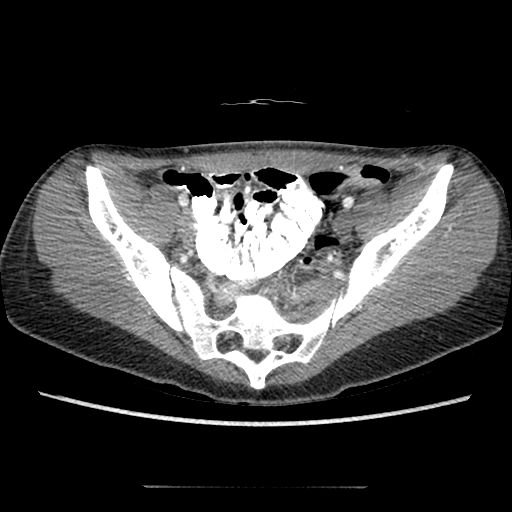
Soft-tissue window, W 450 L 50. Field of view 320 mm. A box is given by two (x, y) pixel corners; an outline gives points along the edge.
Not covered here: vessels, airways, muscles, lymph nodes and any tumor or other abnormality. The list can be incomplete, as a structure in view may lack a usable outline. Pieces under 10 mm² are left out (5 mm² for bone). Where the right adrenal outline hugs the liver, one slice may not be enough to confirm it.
Axial CT image, 15-year-old female, IV and oral contrast given.
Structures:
| Organ or tissue | Where |
|---|---|
| Small intestine | outline (264, 166) (275, 166) (302, 176) (309, 190) (323, 204) (323, 214) (302, 248) (276, 271) (238, 278) (219, 275) (204, 264) (196, 251) (197, 222) (191, 195) (163, 185) (160, 174) (167, 168) (181, 172) (233, 172) |
| Uterus and cervix | (235, 279)-(260, 288) |
| Large intestine | outline (362, 162) (374, 162) (388, 167) (394, 180) (384, 186) (364, 187) (345, 192) (338, 199) (330, 220) (331, 227) (341, 246) (325, 253) (316, 264) (312, 275) (296, 272) (290, 265) (319, 229) (327, 208) (324, 201) (311, 189) (307, 180) (308, 173) (318, 170) (346, 170) |
| Bones | outline (445, 165) (451, 166) (452, 173) (437, 223) (402, 257) (380, 285) (327, 328) (307, 361) (291, 361) (273, 368) (266, 374) (261, 387) (252, 386) (246, 372) (223, 357) (203, 359) (186, 331) (174, 329) (156, 313) (128, 278) (122, 260) (93, 222) (88, 207) (86, 170) (91, 166) (100, 170) (111, 200) (128, 226) (153, 244) (170, 265) (196, 283) (208, 317) (223, 320) (234, 312) (238, 296) (259, 295) (266, 298) (287, 322) (305, 324) (346, 293) (350, 271) (364, 246) (380, 232) (404, 219) (421, 201) with a hole (228, 329) (237, 331) (246, 346) (266, 349) (267, 356) (254, 363) (236, 350) (221, 354) (216, 349) (215, 339) (221, 331) with a hole (286, 333) (297, 333) (302, 337) (299, 347) (289, 354) (272, 347) (272, 340) |
| Skin surface | outline (248, 140) (306, 140) (381, 148) (448, 144) (474, 155) (499, 184) (510, 214) (510, 297) (497, 330) (478, 343) (418, 369) (351, 389) (330, 399) (294, 405) (244, 406) (217, 402) (96, 365) (38, 341) (14, 326) (1, 297) (1, 241) (30, 189) (63, 155) (91, 144) (163, 148) |